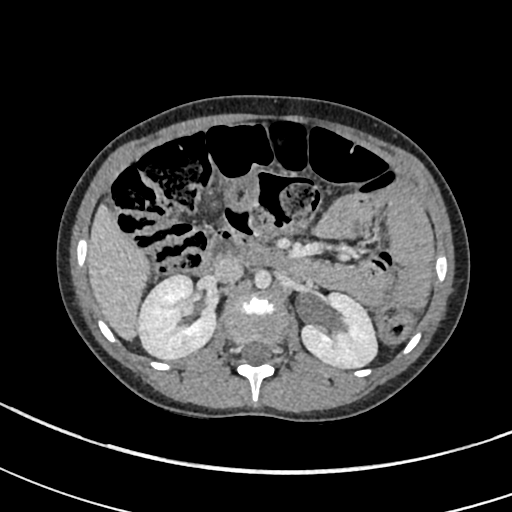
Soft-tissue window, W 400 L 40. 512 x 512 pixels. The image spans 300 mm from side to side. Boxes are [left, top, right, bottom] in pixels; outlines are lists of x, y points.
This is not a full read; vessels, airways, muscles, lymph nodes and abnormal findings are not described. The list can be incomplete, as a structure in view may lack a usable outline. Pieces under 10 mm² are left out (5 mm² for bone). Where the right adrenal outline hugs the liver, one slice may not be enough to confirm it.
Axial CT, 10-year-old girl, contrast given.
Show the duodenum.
Outline 219,228 225,228 260,246 281,250 291,261 289,269 286,272 282,272 270,266 249,264 232,257 225,257 213,261 208,254 210,241 215,231.
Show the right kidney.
Outline 177,274 187,276 193,286 189,298 193,308 177,325 181,328 188,326 205,312 214,309 215,329 208,341 198,349 178,358 158,359 148,353 140,341 137,329 138,315 142,302 151,289 163,279.
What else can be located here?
Vertebral canal: [242, 341, 271, 366]
Liver: outline 100,203 109,212 116,229 150,264 149,278 135,315 135,336 131,340 119,336 107,322 90,287 88,245 94,214
Small bowel: outline 400,177 423,204 434,236 430,295 420,313 410,310 402,302 397,282 384,286 370,310 344,291 301,282 288,275 296,258 318,257 350,264 361,261 373,249 383,247 388,236 384,221 378,217 363,224 363,234 356,240 324,239 310,232 336,198 351,193 379,193
Large bowel: outline 271,118 292,119 329,128 381,156 393,166 396,177 391,184 376,192 360,192 351,184 333,186 317,177 315,179 325,200 313,224 302,234 280,236 269,244 224,225 214,210 203,207 191,220 209,231 202,271 195,275 178,271 156,276 148,256 116,223 107,199 112,180 137,155 168,138 219,123; [372, 283, 413, 348]
Left kidney: outline 332,292 340,292 351,297 367,312 371,320 378,350 377,354 361,367 346,369 330,365 312,354 302,342 301,331 307,324 331,333 343,332 346,329 343,321 328,303 327,297
Bone: [78, 240, 86, 265]; [99, 321, 114, 341]; [151, 362, 168, 370]; outline 242,364 247,364 252,367 267,364 274,369 271,375 266,376 261,380 258,388 257,399 255,401 252,397 252,387 250,381 247,377 239,373 237,370 237,368; [243, 297, 273, 313]; [355, 370, 370, 376]; [404, 334, 419, 353]; [436, 257, 445, 280]
Body surface (skin): outline 240,94 316,98 350,106 386,122 413,141 433,162 451,190 463,219 469,248 469,283 454,330 437,354 405,386 375,407 342,421 303,424 258,415 204,419 156,407 129,389 101,363 74,327 62,300 56,269 58,230 68,198 93,159 118,135 165,110 204,98